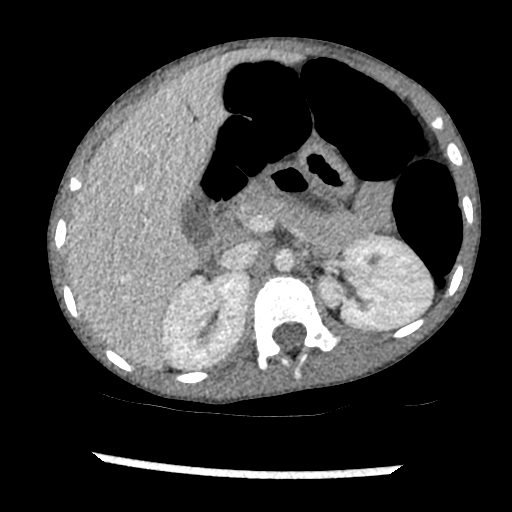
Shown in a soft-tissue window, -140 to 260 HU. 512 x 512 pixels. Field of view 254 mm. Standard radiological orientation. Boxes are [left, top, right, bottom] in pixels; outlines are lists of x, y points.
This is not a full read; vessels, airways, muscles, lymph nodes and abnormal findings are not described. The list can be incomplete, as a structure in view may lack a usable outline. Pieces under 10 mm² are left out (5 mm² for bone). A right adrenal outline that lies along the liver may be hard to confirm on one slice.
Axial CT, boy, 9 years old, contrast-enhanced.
Structures:
| Structure | Location |
|---|---|
| Vertebral canal | [274, 322, 306, 349] |
| Liver | outline 250,47 305,57 291,63 271,56 240,59 230,64 222,75 221,115 205,161 176,215 179,233 197,253 196,264 164,300 157,328 157,344 167,368 152,369 128,359 108,345 78,308 66,263 66,238 74,199 102,141 139,106 190,68 225,52; area 71.3 cm² |
| Gallbladder | [179, 198, 215, 249]; area 3.4 cm² |
| Stomach | outline 309,142 321,142 328,146 353,174 355,190 347,206 336,213 315,215 301,210 284,197 258,196 241,203 236,200 236,195 269,168 294,159; area 12.6 cm² |
| Pancreas | outline 258,198 285,200 299,211 318,218 349,213 358,218 367,232 361,237 353,238 342,251 334,254 315,246 306,235 283,218 273,215 256,215 247,222 247,226 253,231 255,237 230,242 227,232 232,217 242,204; area 8.9 cm² |
| Duodenum | outline 232,199 234,199 239,204 239,206 232,214 225,232 225,238 230,246 221,253 218,260 219,264 227,269 220,273 206,274 200,268 200,256 217,236 217,231 210,217 210,210 216,204 227,202; area 3.4 cm² |
| Small bowel | [351, 180, 398, 237]; area 4.5 cm² |
| Large bowel | outline 313,56 335,58 385,84 414,111 441,150 455,180 463,219 461,251 443,289 437,287 429,269 398,233 392,212 395,181 392,178 360,180 342,155 317,136 310,137 292,157 272,163 228,199 209,206 192,192 220,128 224,111 224,78 228,69 243,60 271,58 291,65; area 68.3 cm² |
| Right kidney | outline 238,270 245,271 250,280 245,326 238,343 221,360 208,367 197,370 172,367 162,353 160,329 173,291 196,274 210,278; area 17.4 cm² |
| Left kidney | outline 371,234 395,238 407,245 427,270 433,285 431,302 420,316 395,329 377,332 346,325 340,316 342,304 328,307 316,286 318,275 330,274 351,300 364,305 366,302 356,294 356,288 343,273 342,256 353,240; area 19.2 cm² |
| Bone | [55, 220, 66, 247]; [64, 286, 77, 316]; [70, 178, 80, 190]; [106, 350, 131, 371]; [177, 371, 206, 383]; outline 277,277 291,277 307,286 321,323 337,340 332,348 326,351 318,346 307,346 304,343 306,327 299,321 284,321 273,329 271,335 279,351 268,356 265,359 266,366 261,368 254,328 254,302 264,285 270,279; [394, 320, 422, 337]; [432, 118, 442, 128]; [447, 143, 462, 165]; [449, 266, 462, 294]; [462, 196, 472, 222] |
| Body surface (skin) | outline 270,37 308,38 363,53 407,76 441,104 467,149 477,181 480,221 471,277 454,311 429,338 400,360 365,377 223,405 159,397 128,383 102,365 85,348 66,320 54,292 48,263 48,222 54,198 84,135 110,104 135,83 165,64 203,48 236,40 |